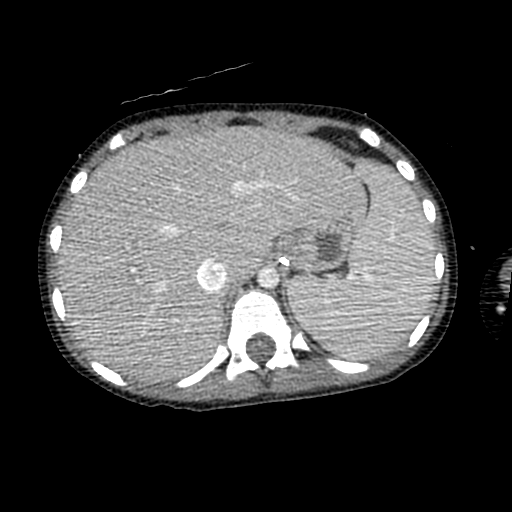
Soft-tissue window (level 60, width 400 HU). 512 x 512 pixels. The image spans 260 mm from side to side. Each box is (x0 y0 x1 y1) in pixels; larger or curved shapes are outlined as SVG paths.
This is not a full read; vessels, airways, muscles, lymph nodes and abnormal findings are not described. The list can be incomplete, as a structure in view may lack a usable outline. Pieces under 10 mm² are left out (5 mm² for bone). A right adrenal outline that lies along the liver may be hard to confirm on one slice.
CT, axial slice, 5-year-old girl, contrast-enhanced.
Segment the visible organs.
Liver at outline M228 127L282 128L333 146L345 157L365 192L363 217L357 224L349 217L338 216L293 233L275 245L252 273L232 283L223 299L221 335L209 356L191 372L172 378L141 379L116 371L87 350L75 334L65 310L59 275L60 252L74 203L105 160L130 144Z. Spinal canal at outline M257 335L268 336L273 343L272 354L269 358L265 360L254 359L248 354L247 351V345L249 340Z. Esophagus: (269 257 279 264). Stomach at outline M336 220H347L355 227L351 247L345 262L335 269L323 272H298L290 269L287 265L285 253L291 240L303 232Z. Spleen: outline M362 160L392 166L417 196L425 220L435 236V281L425 313L396 349L379 357L352 360L331 353L309 335L290 307L287 286L294 275L331 274L343 268L352 256L371 202L369 188L355 175V165Z. Bones at (50 226 61 250); (52 288 65 319); (71 172 86 192); (92 362 124 385); (110 134 124 149); outline M219 345L225 347L228 353L227 356L197 382L185 387L180 386L178 383L182 379L201 369L213 357Z; outline M251 291L266 293L277 304L285 323L291 330L289 347L296 364H288L282 368L276 366L273 369L268 367L266 363L273 357L276 346L271 336L259 331L245 342V352L258 366L255 369H247L236 374L230 380L226 375V370L232 352L227 345L232 326V311L237 301Z; (292 333 307 349); (331 359 367 374); (360 128 379 145); (397 160 414 179); (409 316 428 346); (422 200 435 222); (435 253 444 278). Skin surface: outline M192 102H303L347 108L378 122L411 151L435 183L445 203L457 252L455 306L441 340L420 363L390 381L345 393L190 411L143 405L115 395L81 375L64 358L48 328L38 285V242L54 193L84 149L121 118L148 108Z.